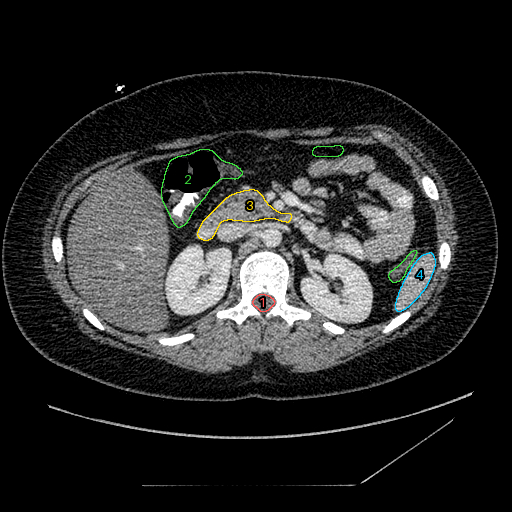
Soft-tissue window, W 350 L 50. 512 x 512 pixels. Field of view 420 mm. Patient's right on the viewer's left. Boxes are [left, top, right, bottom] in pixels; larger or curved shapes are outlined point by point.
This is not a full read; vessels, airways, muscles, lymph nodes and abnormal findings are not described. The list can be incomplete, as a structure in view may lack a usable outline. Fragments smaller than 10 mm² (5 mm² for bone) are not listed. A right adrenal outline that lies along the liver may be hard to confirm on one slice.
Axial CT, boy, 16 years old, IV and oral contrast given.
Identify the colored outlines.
1: spinal canal
2: large intestine
3: duodenum
4: spleen
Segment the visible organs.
The spinal canal is at outline 259,294 268,295 275,301 274,304 266,311 260,311 252,303 253,299. Liver: outline 123,167 131,167 149,181 159,196 165,217 167,253 162,295 167,322 154,331 130,331 106,320 78,293 68,270 68,229 76,209 87,189 98,178. The spleen is at outline 429,252 431,252 434,256 435,266 426,287 408,307 401,311 397,311 395,309 395,302 404,279 416,260 421,255. Duodenum: outline 249,189 257,190 267,203 277,211 281,213 290,213 290,220 286,222 274,218 254,221 228,219 219,224 212,238 203,240 198,237 197,232 202,221 226,197 236,192. Small intestine at outline 356,153 371,157 383,174 409,189 413,197 415,223 411,239 404,250 382,263 321,247 311,241 298,225 300,218 307,218 324,228 357,238 363,239 370,234 370,227 356,206 369,203 383,210 388,207 360,177 337,174 309,178 310,169 316,161. The large intestine is at outline 199,149 212,150 222,160 240,168 242,174 235,179 222,178 216,182 192,212 187,222 177,227 170,218 161,197 164,174 171,159; outline 334,145 340,145 343,148 342,153 338,156 315,156 312,154 312,150 316,146; outline 413,250 416,250 417,252 407,268 404,276 399,281 392,282 388,277 389,272 396,267. The right kidney is at outline 191,243 198,244 204,252 217,247 228,248 231,251 231,263 225,291 219,299 204,311 183,316 173,311 168,304 165,281 172,261. Left kidney at outline 329,254 338,254 356,263 364,271 371,284 373,294 371,310 369,315 359,323 346,324 336,321 313,308 302,296 300,289 302,277 307,273 315,272. Bones at outline 55,240 59,240 61,244 61,257 59,259 55,257 52,247 52,244; [84, 311, 102, 328]; outline 185,334 190,334 191,338 173,345 165,345 161,342 161,340 164,338 174,338; outline 261,252 276,254 285,262 288,272 285,290 286,302 294,308 308,312 308,318 297,319 289,323 280,315 271,313 276,300 267,291 261,291 253,296 251,304 256,312 241,322 229,317 221,318 217,315 219,312 232,308 239,303 242,297 240,269 250,256; [324, 322, 342, 333]; outline 405,312 407,312 409,315 402,323 388,331 385,329 393,319; outline 425,178 428,178 435,186 437,191 437,197 434,199 428,195 424,188 423,180; outline 444,244 446,244 449,248 449,260 444,267 440,262 440,249. The skin surface is at outline 239,70 327,76 374,86 419,111 469,159 493,208 497,228 497,264 491,290 479,316 461,342 442,359 397,381 348,395 289,402 237,399 219,403 188,403 126,393 66,371 42,356 24,337 12,315 1,280 1,237 14,199 39,158 73,124 121,92 131,92 188,74.